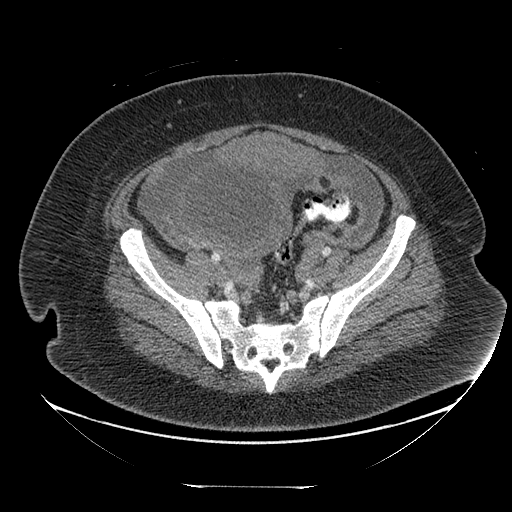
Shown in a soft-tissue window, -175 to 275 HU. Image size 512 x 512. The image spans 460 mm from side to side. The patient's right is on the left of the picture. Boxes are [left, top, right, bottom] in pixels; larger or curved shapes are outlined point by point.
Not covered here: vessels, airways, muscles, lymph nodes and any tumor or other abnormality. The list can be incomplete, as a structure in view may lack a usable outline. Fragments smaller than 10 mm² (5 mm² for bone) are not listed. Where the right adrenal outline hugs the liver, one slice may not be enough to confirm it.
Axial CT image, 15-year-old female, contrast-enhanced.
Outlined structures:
- Urinary bladder: outline 218,156 236,158 255,170 278,176 284,182 282,228 268,246 253,253 243,255 209,241 191,241 175,224 173,200 178,189 191,171
- Large intestine: outline 333,188 346,189 351,193 352,208 348,218 335,225 327,223 321,217 310,224 305,223 293,246 294,260 289,265 283,265 276,261 274,259 274,251 295,228 301,215 305,198 316,192
- Skeleton: outline 400,216 411,218 415,224 392,272 356,305 335,344 323,356 313,351 303,367 284,370 270,392 256,371 237,366 231,352 234,346 227,337 220,338 222,366 210,361 181,313 142,278 120,243 126,231 131,228 139,230 152,265 167,285 188,299 198,300 203,306 208,301 233,301 239,308 238,322 243,328 254,324 293,326 300,321 304,307 310,301 319,296 329,299 370,271 386,250 with a hole 287,341 293,347 291,354 282,351 with a hole 251,345 258,352 252,357 247,355 with a hole 271,357 278,357 281,362 270,373 260,360
- Outer skin contour: outline 265,72 327,76 387,100 423,126 459,171 479,206 485,224 484,243 476,260 478,268 505,302 494,350 481,373 469,385 421,399 343,429 290,436 273,436 291,433 227,433 233,436 229,436 177,429 118,409 73,383 50,363 47,345 57,326 51,316 36,320 26,310 19,287 19,257 39,197 63,152 102,113 159,86 214,74; [238, 436, 266, 437]